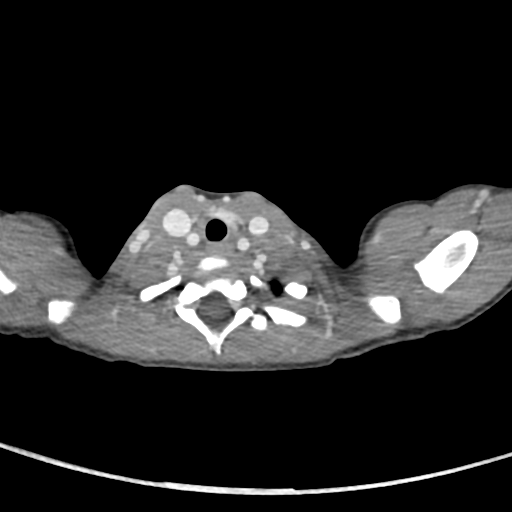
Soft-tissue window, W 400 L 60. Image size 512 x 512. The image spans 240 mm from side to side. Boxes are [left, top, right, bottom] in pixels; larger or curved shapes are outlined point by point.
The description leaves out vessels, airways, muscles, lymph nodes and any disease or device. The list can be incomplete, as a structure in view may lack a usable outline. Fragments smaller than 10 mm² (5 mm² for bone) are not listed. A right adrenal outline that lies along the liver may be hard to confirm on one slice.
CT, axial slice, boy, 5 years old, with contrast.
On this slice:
[{"structure": "spinal canal", "location": ["[197, 292, 231, 322]"]},
{"structure": "esophagus", "location": ["[206, 241, 233, 254]"]},
{"structure": "skeleton", "location": ["[0, 271, 15, 293]", "[48, 300, 72, 322]", "[140, 275, 180, 301]", "outline 216,279 227,279 231,284 240,280 245,286 246,293 239,300 231,300 221,291 212,289 205,295 183,306 185,308 191,308 212,333 219,335 234,319 236,312 243,307 249,308 253,314 262,316 266,321 264,329 256,329 252,325 254,317 250,315 223,338 219,346 219,353 196,327 179,316 175,308 178,303 178,297 187,284 192,282 203,287", "[199, 257, 226, 270]", "outline 267,306 278,307 293,312 304,317 305,320 302,324 298,326 276,323 265,309", "[285, 282, 306, 298]", "[369, 296, 400, 323]", "outline 461,230 468,230 477,238 478,243 474,256 467,267 453,282 442,292 437,292 424,284 414,266 439,243 453,233"]},
{"structure": "outer skin contour", "location": ["outline 475,183 510,186 511,291 510,295 482,314 454,329 320,367 284,371 149,367 99,359 44,340 1,335 1,210 39,212 54,218 67,229 83,260 90,267 100,269 112,261 153,204 170,190 192,186 217,192 252,192 275,204 331,252 346,257 354,250 368,221 382,209"]}]